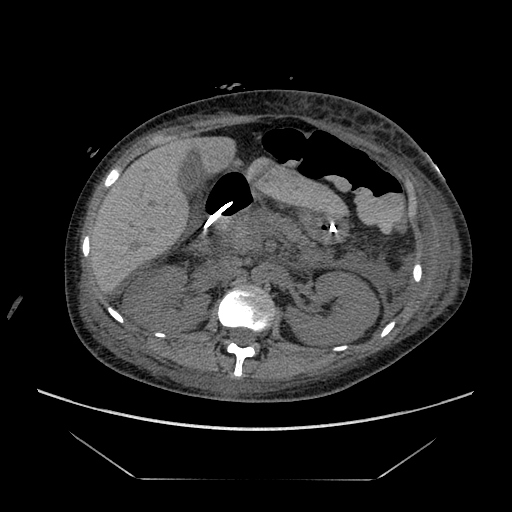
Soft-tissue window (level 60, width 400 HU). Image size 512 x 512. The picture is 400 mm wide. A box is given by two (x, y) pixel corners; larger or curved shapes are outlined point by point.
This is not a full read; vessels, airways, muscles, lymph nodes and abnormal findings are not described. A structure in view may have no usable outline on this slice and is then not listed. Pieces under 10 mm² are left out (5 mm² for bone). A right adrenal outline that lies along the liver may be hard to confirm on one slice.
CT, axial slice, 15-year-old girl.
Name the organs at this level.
Liver, right kidney, gallbladder, duodenum, pancreas, spinal canal, large intestine, left kidney and stomach.
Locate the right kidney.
Outline (168, 265) (183, 268) (188, 283) (210, 297) (203, 320) (187, 331) (165, 332) (144, 328) (126, 318) (120, 308) (124, 291) (135, 279) (154, 268).
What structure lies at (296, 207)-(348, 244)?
Stomach.
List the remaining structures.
Liver: outline (204, 137) (231, 138) (235, 148) (233, 158) (222, 170) (210, 172) (204, 167) (200, 150) (193, 146) (188, 149) (176, 175) (188, 209) (181, 233) (171, 246) (138, 264) (111, 293) (105, 294) (98, 285) (92, 264) (92, 237) (105, 197) (126, 170) (147, 153) (175, 141); outline (262, 157) (267, 157) (278, 166) (295, 172) (329, 190) (342, 202) (348, 213) (341, 215) (288, 203) (262, 191) (253, 185) (247, 177) (249, 166)
Gallbladder: (178, 148)-(203, 196)
Duodenum: outline (230, 169) (238, 170) (244, 174) (253, 193) (254, 201) (249, 207) (225, 221) (215, 231) (207, 254) (196, 253) (192, 250) (191, 243) (200, 223) (201, 203) (204, 194) (218, 175)
Pancreas: outline (260, 210) (285, 216) (309, 239) (322, 248) (322, 254) (316, 257) (307, 257) (294, 243) (278, 237) (267, 237) (264, 240) (264, 251) (260, 254) (241, 255) (229, 251) (223, 243) (223, 235) (227, 227) (235, 219)
Spinal canal: (229, 326)-(254, 344)
Large intestine: outline (277, 125) (322, 129) (367, 152) (404, 188) (406, 231) (384, 233) (376, 224) (364, 223) (358, 217) (352, 191) (342, 191) (329, 181) (311, 179) (268, 155) (260, 146) (259, 139) (266, 130)
Left kidney: outline (335, 271) (352, 274) (362, 280) (375, 295) (379, 313) (371, 325) (352, 341) (338, 345) (305, 343) (294, 334) (289, 321) (289, 311) (296, 306) (309, 309) (316, 298) (318, 278)
Bones: (83, 238)-(89, 254); (106, 170)-(117, 185); (109, 309)-(121, 321); outline (236, 290) (246, 294) (242, 295) (240, 299) (250, 306) (253, 310) (253, 319) (255, 321) (265, 321) (265, 324) (261, 328) (252, 329) (241, 325) (229, 326) (221, 322) (218, 316) (218, 309) (220, 303) (229, 293); outline (230, 344) (235, 344) (240, 348) (250, 347) (253, 349) (253, 354) (251, 356) (246, 357) (243, 360) (241, 364) (241, 373) (239, 375) (236, 375) (234, 373) (236, 367) (236, 356) (228, 350); (337, 347)-(343, 349); (382, 323)-(393, 335); (414, 266)-(421, 280)
Skin surface: outline (227, 89) (301, 90) (330, 94) (380, 113) (405, 131) (432, 160) (465, 220) (471, 243) (471, 274) (458, 308) (436, 331) (402, 357) (337, 393) (316, 399) (273, 403) (218, 401) (174, 393) (108, 367) (87, 349) (72, 325) (64, 284) (66, 237) (78, 198) (98, 162) (125, 136) (151, 118)